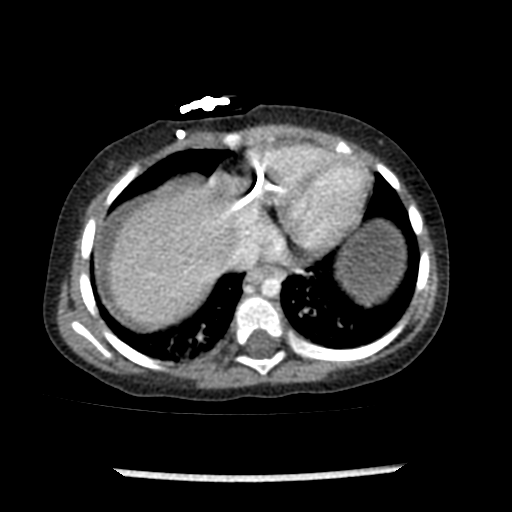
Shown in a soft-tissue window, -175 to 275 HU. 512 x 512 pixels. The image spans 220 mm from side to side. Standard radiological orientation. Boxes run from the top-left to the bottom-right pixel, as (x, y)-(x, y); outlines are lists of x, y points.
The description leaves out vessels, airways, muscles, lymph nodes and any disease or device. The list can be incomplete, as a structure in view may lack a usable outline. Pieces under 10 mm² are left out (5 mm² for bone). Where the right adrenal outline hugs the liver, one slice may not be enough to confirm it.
Axial CT, girl, younger than 2 years, IV and oral contrast given.
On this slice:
| Organ or tissue | Where |
|---|---|
| Right lung | outline (229, 274) (242, 276) (241, 293) (224, 334) (209, 346) (206, 346) (205, 337) (200, 332) (187, 337) (174, 336) (170, 342) (171, 356) (163, 359) (151, 356) (139, 351) (119, 337) (104, 318) (103, 312) (105, 311) (120, 325) (136, 334) (152, 334) (176, 329) (198, 311) (217, 282); outline (189, 149) (226, 150) (229, 153) (208, 175) (196, 171) (178, 173) (152, 189) (116, 203) (125, 188) (155, 163) (171, 154) |
| Liver | outline (205, 185) (211, 190) (231, 241) (232, 252) (228, 261) (196, 303) (177, 319) (166, 324) (152, 324) (127, 315) (112, 295) (110, 279) (113, 245) (120, 228) (147, 202) |
| Heart | outline (277, 140) (300, 140) (349, 156) (365, 165) (373, 178) (363, 216) (357, 226) (322, 256) (298, 267) (258, 263) (241, 256) (218, 208) (211, 184) (214, 171) (232, 156) |
| Spinal canal | (246, 331)-(274, 357) |
| Esophagus | (247, 271)-(262, 284) |
| Left lung | outline (377, 174) (395, 191) (415, 239) (418, 259) (413, 290) (400, 317) (382, 334) (357, 345) (329, 346) (292, 325) (281, 303) (283, 283) (292, 276) (330, 280) (363, 310) (384, 306) (391, 300) (405, 278) (409, 253) (405, 235) (392, 220) (382, 215) (366, 215) with a hole (304, 305) (314, 308) (316, 313) (300, 317) (297, 313) |
| Bones | outline (73, 322) (77, 322) (82, 325) (110, 355) (108, 357) (104, 355) (91, 341) (78, 333) (72, 327); (80, 274)-(94, 313); (81, 219)-(95, 257); outline (105, 332) (113, 335) (135, 351) (153, 361) (159, 367) (147, 367) (132, 361) (112, 345) (105, 336); outline (134, 168) (136, 168) (137, 170) (133, 177) (118, 194) (109, 203) (107, 203) (108, 195) (114, 186) (129, 171); (224, 134)-(240, 146); (237, 297)-(281, 343); (237, 352)-(283, 375); outline (400, 326) (401, 328) (396, 335) (377, 351) (363, 358) (345, 361) (324, 360) (304, 355) (294, 349) (291, 343) (290, 336) (291, 334) (293, 338) (298, 342) (305, 342) (322, 348) (332, 350) (349, 350) (372, 344); (337, 143)-(350, 154); (380, 167)-(397, 187); (410, 208)-(421, 231); (417, 252)-(429, 289) |
| Skin surface | outline (263, 108) (311, 109) (360, 122) (388, 138) (417, 169) (439, 209) (449, 261) (443, 316) (428, 343) (399, 370) (334, 391) (242, 396) (221, 401) (135, 395) (110, 385) (73, 363) (50, 338) (44, 322) (43, 304) (58, 219) (80, 175) (111, 144) (155, 122) (238, 118) |